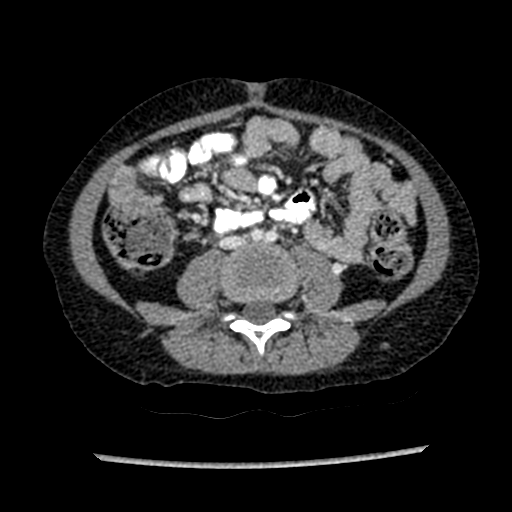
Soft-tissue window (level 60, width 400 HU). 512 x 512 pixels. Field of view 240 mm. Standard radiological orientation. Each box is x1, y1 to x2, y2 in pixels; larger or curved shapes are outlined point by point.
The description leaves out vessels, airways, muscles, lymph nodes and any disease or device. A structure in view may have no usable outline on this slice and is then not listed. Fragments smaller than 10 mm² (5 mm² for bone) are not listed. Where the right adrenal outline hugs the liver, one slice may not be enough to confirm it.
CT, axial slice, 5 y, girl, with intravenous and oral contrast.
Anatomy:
- Large intestine: outline [139, 203, 166, 204, 173, 213, 175, 225, 175, 244, 169, 262, 144, 276, 130, 273, 120, 263, 106, 246, 101, 229, 106, 210]; x1=369 y1=211 x2=412 y2=278
- Small intestine: outline [266, 116, 288, 122, 300, 132, 326, 128, 351, 138, 385, 166, 393, 180, 413, 187, 416, 219, 410, 222, 391, 207, 379, 208, 365, 230, 364, 259, 351, 265, 318, 253, 302, 229, 291, 223, 272, 222, 219, 231, 215, 226, 214, 210, 198, 201, 157, 199, 113, 203, 109, 200, 114, 176, 126, 164, 146, 154, 186, 146, 216, 134, 235, 132, 250, 121]
- Bones: outline [276, 318, 280, 318, 288, 322, 290, 325, 285, 330, 279, 330, 274, 332, 265, 341, 262, 353, 258, 351, 257, 346, 254, 342, 244, 333, 235, 331, 230, 327, 230, 325, 238, 319, 246, 320, 255, 325, 263, 325]
- Skin surface: outline [205, 77, 244, 80, 301, 77, 338, 86, 388, 113, 435, 157, 455, 184, 469, 211, 478, 245, 479, 274, 467, 309, 434, 352, 407, 371, 388, 379, 307, 393, 272, 394, 199, 383, 139, 383, 105, 366, 78, 340, 64, 316, 44, 258, 43, 234, 50, 208, 79, 162, 117, 120, 159, 92]